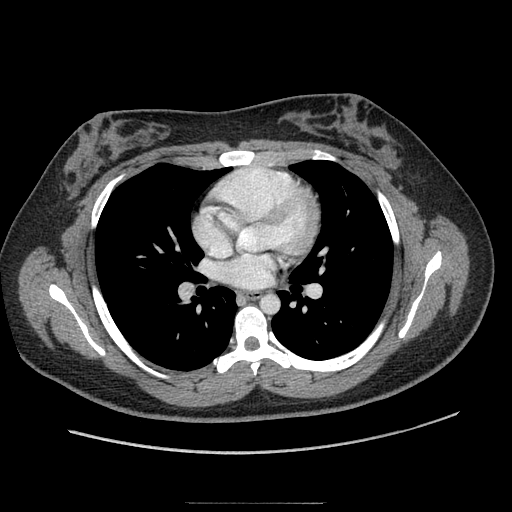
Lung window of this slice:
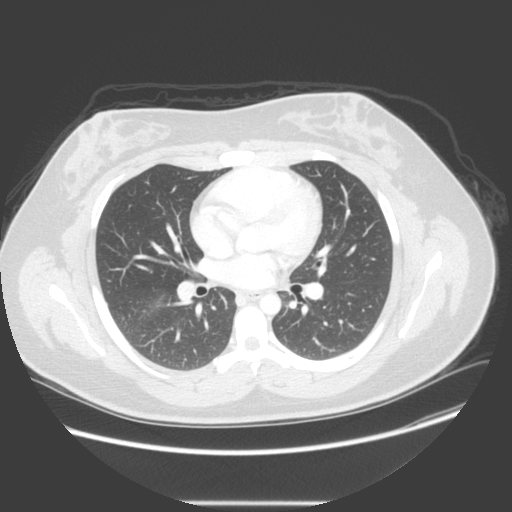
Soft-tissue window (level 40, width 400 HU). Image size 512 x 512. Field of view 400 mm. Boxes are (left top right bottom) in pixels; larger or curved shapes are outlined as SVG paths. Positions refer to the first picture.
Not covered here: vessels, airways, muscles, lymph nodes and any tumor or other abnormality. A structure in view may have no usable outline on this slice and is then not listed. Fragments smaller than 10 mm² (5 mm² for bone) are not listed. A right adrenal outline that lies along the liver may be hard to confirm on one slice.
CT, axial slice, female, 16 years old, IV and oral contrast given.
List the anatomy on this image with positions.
- Right breast: outline M132 109L196 113L204 118L207 130L197 141L149 149L122 161L95 179L60 217L51 219L44 216L37 205L38 186L63 143L92 116Z; area 51.3 cm²
- Right lung: outline M157 164L198 171L225 170L193 201L189 228L203 255L196 263L183 264L204 280L185 279L181 282L177 286L178 301L175 304H190L199 286L207 290L221 286L235 295L236 308L225 348L208 363L193 369L165 367L151 361L130 344L108 308L96 268V229L110 196L127 180Z with a hole M167 225L178 237L181 253L173 249L165 229Z with a hole M152 241L159 245L165 253L159 254L151 244Z with a hole M139 253L147 257L135 258L134 256Z with a hole M198 303L202 305V312L197 316L195 306Z; area 115.6 cm²
- Heart: outline M252 165L275 167L299 176L315 192L320 214L317 236L301 261L281 275L261 279L236 277L219 269L200 248L192 232L195 213L211 186L228 172Z; area 70.0 cm²
- Esophagus: (244 291 262 300)
- Vertebral canal: (245 337 259 349)
- Left breast: outline M312 94L360 95L383 109L422 142L426 153L422 169L415 175L401 177L343 147L281 137L261 124L259 111L267 102Z; area 48.6 cm²
- Left lung: outline M307 160H328L356 176L377 201L393 246L389 291L371 330L352 349L325 359H310L295 353L280 342L272 329V319L282 306L278 293L282 290L292 293L290 275L312 251L322 228L320 194L291 168Z with a hole M325 245L330 247L326 270L319 276L317 268L321 262L315 255Z with a hole M311 281H317L324 288L318 300L301 296L300 284Z with a hole M292 299L298 303L289 308L286 306Z with a hole M304 304L308 306L305 314L301 312Z; area 89.5 cm²
- Bone: outline M52 284L57 286L64 293L66 299L77 316L86 326L90 338L103 349V355H101L86 339L72 312L64 304L54 299L50 295L49 288Z; outline M120 176L121 178L113 185L109 192L107 199L101 209L97 222L94 225H92V210L96 200L106 186L111 181Z; outline M94 290H96L101 296L111 319L130 351L142 364L153 371L162 374L164 376L163 377L147 371L140 366L130 358L114 341L104 326L98 313L93 296Z; outline M248 306H252L262 313L266 324L265 330L268 334L272 333L281 347L269 338L267 343L270 346L284 354L288 351L306 360L323 361L343 356L359 347L380 328L369 349L357 361L342 369L316 371L296 368L291 364L288 367H283L270 358H262L258 360L259 365L255 374L250 366L253 363L247 360H238L224 372H219L217 363L220 357L232 352L237 346L236 317L241 310Z with a hole M251 335L256 337L260 343V346L253 351L244 347L245 340Z; (220 151 254 165); (310 150 334 159); outline M380 194L387 200L393 212L398 230L397 241L392 236L388 222L380 204Z; outline M437 252H440L441 254L440 266L434 270L427 279L425 291L415 310L411 323L403 337H400L399 332L407 321V317L412 307V304L422 290L425 281L426 266Z
- Body surface (skin): outline M305 94H356L375 103L407 126L429 148L477 208L493 251V284L477 329L454 358L419 383L373 403L321 415L236 423L163 421L122 413L75 393L42 375L24 360L14 338L1 291V242L56 152L84 120L103 112L147 108L220 112Z